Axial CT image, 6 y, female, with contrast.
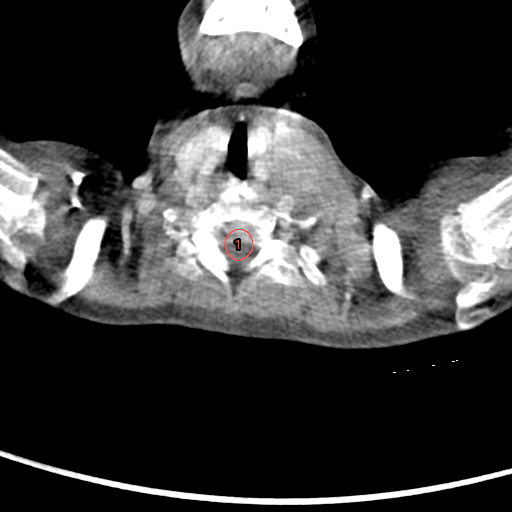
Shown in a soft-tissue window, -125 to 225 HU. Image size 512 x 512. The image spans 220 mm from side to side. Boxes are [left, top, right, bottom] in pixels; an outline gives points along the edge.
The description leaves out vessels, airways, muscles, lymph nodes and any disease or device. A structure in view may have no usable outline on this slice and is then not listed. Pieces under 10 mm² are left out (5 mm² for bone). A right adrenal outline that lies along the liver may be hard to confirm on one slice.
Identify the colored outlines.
1: vertebral canal
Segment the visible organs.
Vertebral canal: [224, 229, 252, 260]
Bone: [0, 162, 43, 231]; outline 92,220 100,220 103,223 103,230 97,254 91,267 91,275 80,289 74,293 68,294 64,289 67,280 66,273 73,258 78,237 84,227; outline 233,180 245,184 253,191 255,204 259,210 266,216 275,217 270,236 284,244 284,264 279,270 285,281 277,281 262,273 259,266 252,265 260,246 257,229 250,223 229,220 213,230 218,249 226,261 225,279 218,277 196,254 188,252 183,246 184,241 192,240 195,231 193,219 219,202; outline 218,0 289,1 301,33 300,43 294,46 258,31 238,31 233,34 215,35 202,32 200,26 204,16 212,2; [374, 226, 401, 291]; outline 510,177 510,246 502,249 496,259 489,263 468,263 449,254 443,245 444,221 455,217 461,206 473,202; [457, 282, 489, 306]
Body surface (skin): outline 192,0 312,1 319,45 307,106 344,161 369,180 385,180 424,160 475,150 510,129 510,315 468,331 408,345 376,350 338,350 180,327 95,323 1,293 1,127 17,132 51,131 116,161 135,159 143,150 160,110 181,82 177,26 184,1